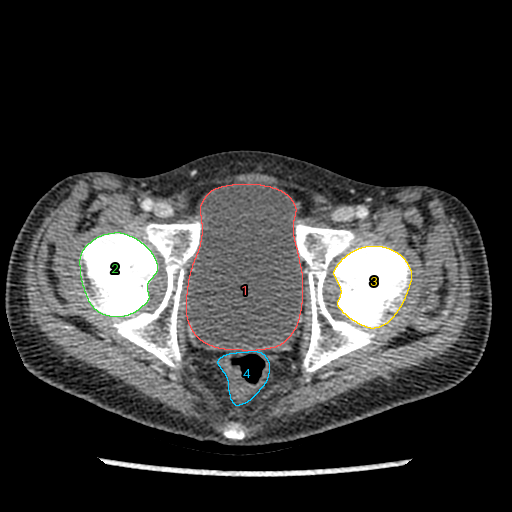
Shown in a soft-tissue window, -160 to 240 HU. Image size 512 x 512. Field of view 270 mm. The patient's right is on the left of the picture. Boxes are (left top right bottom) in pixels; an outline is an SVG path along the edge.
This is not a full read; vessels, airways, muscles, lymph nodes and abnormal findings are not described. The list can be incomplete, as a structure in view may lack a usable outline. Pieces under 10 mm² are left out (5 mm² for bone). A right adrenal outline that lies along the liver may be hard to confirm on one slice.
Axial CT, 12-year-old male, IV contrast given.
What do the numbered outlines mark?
1: urinary bladder
2: right femoral head
3: left femoral head
4: rectum
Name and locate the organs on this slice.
Right femoral head: outline M114 232L139 240L151 251L157 263V271L147 284V302L135 312L124 316H109L94 309L88 301L80 276L79 259L84 247L96 237Z
Urinary bladder: outline M232 184H260L276 188L287 194L296 208L293 235L302 272L301 310L291 335L275 347L256 350L214 347L200 340L187 320L188 279L202 234L200 205L211 190Z
Rectum: (217 351 269 405)
Left femoral head: outline M365 246H382L397 252L411 270V281L401 306L387 323L374 328L357 323L338 307L341 291L333 274L342 258Z
Other bones: outline M195 223H199L200 226L197 247L177 268L184 272L176 315V339L180 355L178 365L170 367L153 353L124 337L114 324L130 320L142 313L152 314L165 296L168 264L151 241L146 228L151 224Z; (224 430 243 438); outline M298 225L345 230L352 234V239L330 260L325 269L322 298L333 320L345 322L356 329L373 334L369 338V343L340 355L313 371L307 370L304 360L312 333L308 275L317 270L300 255L296 242Z
Skin surface: outline M240 150L296 158L380 186H427L458 199L470 212L481 235L491 286L489 334L472 371L455 386L432 397L330 431L259 447H229L152 429L57 389L34 375L16 345L3 289L16 237L40 198L58 182L76 174L109 172L149 176L207 155Z